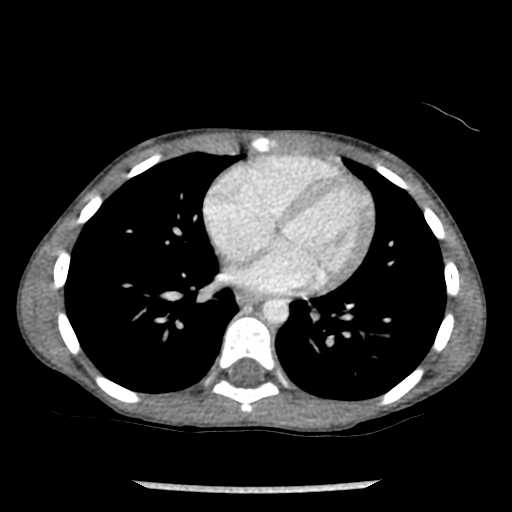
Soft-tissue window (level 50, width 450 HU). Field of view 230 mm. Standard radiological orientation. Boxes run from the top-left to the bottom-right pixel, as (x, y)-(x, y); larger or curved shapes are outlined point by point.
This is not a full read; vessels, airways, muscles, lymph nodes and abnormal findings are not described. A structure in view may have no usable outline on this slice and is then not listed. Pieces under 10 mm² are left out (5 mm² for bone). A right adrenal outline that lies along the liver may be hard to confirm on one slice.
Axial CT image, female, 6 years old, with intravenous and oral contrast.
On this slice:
| Organ or tissue | Where |
|---|---|
| Right lung | outline (198, 153) (230, 156) (235, 160) (211, 180) (201, 200) (200, 218) (217, 262) (217, 271) (207, 283) (200, 287) (191, 285) (189, 290) (195, 294) (196, 304) (217, 302) (217, 295) (228, 290) (237, 310) (225, 325) (212, 363) (196, 381) (181, 389) (138, 391) (117, 383) (98, 368) (84, 350) (70, 322) (66, 309) (66, 281) (72, 252) (86, 223) (128, 181) (163, 162) with a hole (173, 225) (178, 225) (183, 231) (180, 238) (171, 232) with a hole (165, 289) (178, 289) (186, 295) (177, 302) (166, 302) (154, 296) with a hole (146, 304) (149, 305) (148, 310) (129, 324) (133, 315) with a hole (167, 311) (171, 320) (168, 324) (151, 321) with a hole (166, 325) (170, 328) (170, 336) (163, 344) (161, 333) |
| Heart | outline (263, 157) (305, 157) (327, 162) (353, 174) (365, 184) (375, 215) (369, 249) (357, 268) (337, 287) (316, 294) (260, 295) (235, 289) (225, 279) (214, 240) (204, 220) (203, 197) (228, 166) |
| Spinal canal | outline (247, 357) (254, 359) (259, 364) (261, 369) (260, 380) (257, 384) (251, 387) (239, 387) (232, 380) (232, 366) (235, 362) |
| Esophagus | (235, 290)-(264, 307) |
| Left lung | outline (349, 160) (375, 171) (403, 190) (415, 203) (437, 241) (445, 283) (443, 315) (421, 360) (386, 391) (362, 399) (323, 397) (307, 391) (290, 378) (276, 350) (276, 336) (290, 317) (290, 305) (304, 301) (311, 323) (318, 322) (322, 315) (313, 301) (344, 284) (361, 266) (372, 244) (376, 232) (376, 202) (364, 180) (346, 164) with a hole (344, 299) (356, 304) (352, 311) (355, 317) (351, 322) (341, 322) (329, 316) (332, 311) (342, 309) with a hole (355, 327) (366, 331) (392, 329) (394, 337) (389, 340) (368, 336) (366, 346) with a hole (330, 333) (336, 335) (336, 343) (327, 348) (323, 340) with a hole (309, 334) (324, 352) (319, 356) (306, 344) |
| Bones | (53, 253)-(69, 286); (58, 315)-(78, 352); (78, 196)-(100, 222); (98, 378)-(136, 402); (128, 155)-(159, 176); outline (223, 381) (234, 388) (244, 389) (255, 389) (259, 388) (264, 384) (270, 383) (275, 386) (278, 391) (275, 394) (261, 397) (255, 401) (250, 402) (249, 405) (251, 406) (251, 409) (249, 411) (242, 410) (241, 402) (221, 393) (217, 393) (214, 390) (214, 387); outline (244, 317) (254, 318) (265, 327) (269, 339) (270, 354) (273, 361) (273, 366) (270, 369) (262, 365) (256, 359) (247, 356) (238, 358) (226, 367) (220, 365) (228, 329) (235, 321); (252, 138)-(269, 151); (378, 165)-(407, 187); (385, 370)-(421, 403); (424, 208)-(444, 237); (435, 315)-(453, 349); (445, 263)-(459, 294) |
| Skin surface | outline (197, 128) (332, 132) (381, 148) (410, 166) (431, 187) (451, 215) (481, 280) (486, 327) (480, 350) (471, 365) (446, 387) (405, 409) (334, 433) (304, 436) (149, 423) (115, 411) (42, 362) (24, 340) (16, 311) (20, 280) (37, 245) (80, 192) (121, 154) (151, 138) |